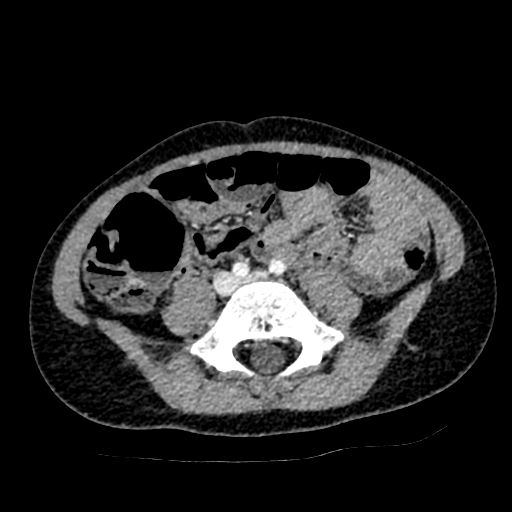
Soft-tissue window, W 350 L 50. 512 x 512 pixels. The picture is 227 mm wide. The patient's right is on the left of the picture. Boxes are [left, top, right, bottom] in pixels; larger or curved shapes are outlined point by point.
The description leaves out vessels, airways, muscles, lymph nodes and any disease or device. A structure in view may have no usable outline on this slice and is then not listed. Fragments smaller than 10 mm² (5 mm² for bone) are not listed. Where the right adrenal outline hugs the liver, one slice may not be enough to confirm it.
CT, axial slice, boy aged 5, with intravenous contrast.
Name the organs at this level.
Large intestine and small intestine.
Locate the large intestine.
Outline 130,190 147,190 169,205 185,222 189,237 195,230 218,237 227,228 238,224 246,226 253,235 237,253 214,265 202,263 189,244 177,271 149,310 138,315 118,313 87,289 82,279 81,262 86,245 103,217.
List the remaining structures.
Small intestine: outline 243,149 366,160 397,184 423,214 431,235 425,265 402,287 388,293 369,295 321,265 305,263 293,267 278,258 264,263 255,259 249,250 255,233 244,221 258,206 256,204 240,214 225,215 199,224 150,189 138,185 153,174; [176, 251, 208, 280]
Bones: outline 253,282 284,285 319,322 339,331 343,337 323,351 317,364 286,375 281,374 302,351 299,340 290,336 246,338 234,345 231,351 251,374 217,369 193,353 191,348 215,325 232,295
Skin surface: outline 274,116 306,118 329,124 391,150 428,171 464,202 483,232 495,274 495,313 478,357 454,383 424,400 312,431 226,437 174,429 111,427 80,415 47,384 36,363 30,340 32,282 50,237 88,193 165,138 206,122 246,121